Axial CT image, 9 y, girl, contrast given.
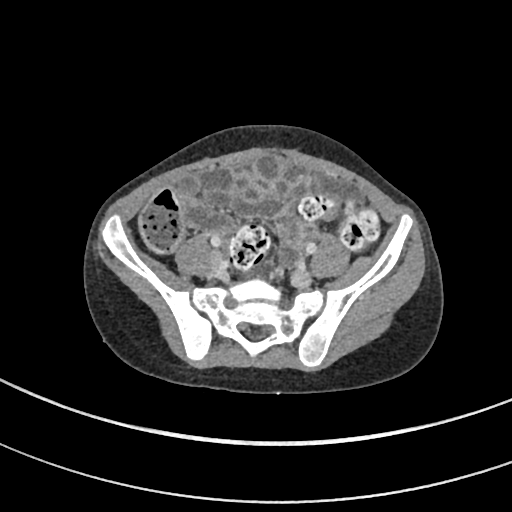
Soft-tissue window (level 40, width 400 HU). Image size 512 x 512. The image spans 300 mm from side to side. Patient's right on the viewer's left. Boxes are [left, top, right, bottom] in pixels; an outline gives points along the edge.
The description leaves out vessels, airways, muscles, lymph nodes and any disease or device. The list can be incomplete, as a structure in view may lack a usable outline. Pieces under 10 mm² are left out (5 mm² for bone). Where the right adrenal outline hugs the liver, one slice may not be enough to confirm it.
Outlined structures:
Large bowel at outline 163,185 168,185 172,189 175,198 181,206 186,223 186,236 184,240 173,253 169,254 156,253 146,246 140,235 137,219 143,205 156,189; outline 252,222 258,223 267,229 271,237 271,243 265,256 258,263 243,270 237,270 229,261 230,234 239,226; outline 309,194 326,194 342,203 354,200 374,210 380,222 380,235 376,242 363,251 353,252 339,238 332,219 308,221 303,218 297,206 300,200. Small bowel: outline 263,152 283,156 301,168 337,174 354,184 364,198 340,200 326,191 317,190 301,195 295,203 295,211 303,221 316,225 319,235 305,246 304,253 291,267 280,261 279,241 272,221 248,217 227,233 202,233 190,226 172,184 177,176 186,172 240,164. Bone: outline 114,216 119,218 123,232 139,259 165,285 174,291 187,292 189,304 209,322 211,338 206,353 200,359 192,359 187,355 176,319 160,292 145,277 118,258 105,242 102,232 106,223; outline 196,288 224,290 226,294 222,303 228,310 234,310 247,303 265,303 287,312 294,306 299,294 315,291 321,294 322,303 313,314 303,320 298,335 291,341 272,344 252,355 238,341 221,334 209,315 198,308 193,301 with a hole 240,321 270,323 275,327 276,332 260,342 249,342 236,329 236,324; outline 253,280 262,281 277,290 279,293 278,298 248,298 244,300 238,300 233,296 230,291 231,288; outline 404,215 407,215 412,223 392,268 352,302 340,320 322,360 317,365 304,364 299,354 300,343 308,329 322,314 328,298 327,293 350,286 372,268 385,251. Body surface (skin) at outline 251,124 296,126 336,140 405,194 423,214 439,261 443,308 431,347 405,373 366,388 330,395 231,393 177,385 149,376 124,362 100,335 88,308 83,272 88,234 101,206 120,187 192,142 219,130.